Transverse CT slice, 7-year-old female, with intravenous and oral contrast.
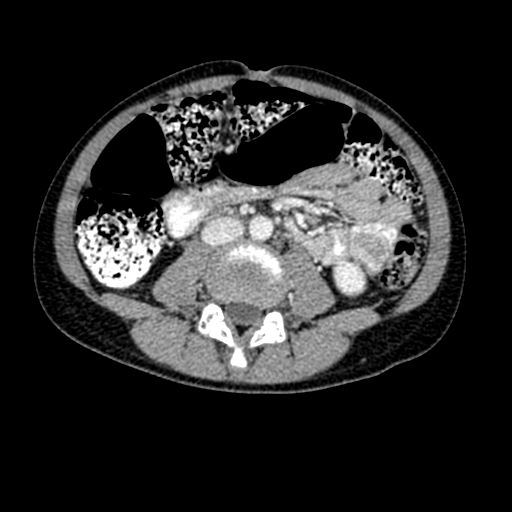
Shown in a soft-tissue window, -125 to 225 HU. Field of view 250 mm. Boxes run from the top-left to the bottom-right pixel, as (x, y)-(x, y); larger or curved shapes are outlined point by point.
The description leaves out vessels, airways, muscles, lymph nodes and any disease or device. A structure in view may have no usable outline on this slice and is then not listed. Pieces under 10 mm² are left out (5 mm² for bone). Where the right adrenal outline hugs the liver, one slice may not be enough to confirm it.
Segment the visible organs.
Large intestine: outline (234, 80) (282, 85) (347, 104) (372, 118) (393, 138) (421, 184) (429, 212) (426, 256) (419, 272) (407, 286) (390, 290) (380, 282) (379, 274) (402, 240) (401, 232) (412, 219) (411, 206) (403, 197) (335, 160) (305, 168) (284, 181) (270, 185) (255, 185) (232, 178) (199, 179) (176, 185) (159, 198) (165, 241) (150, 266) (132, 285) (126, 288) (107, 287) (86, 269) (76, 251) (74, 223) (84, 182) (101, 150) (148, 107); about 83.3 cm² on this slice. Small intestine at outline (329, 163) (349, 168) (399, 199) (409, 211) (397, 228) (393, 248) (377, 269) (371, 269) (357, 257) (349, 216) (317, 197) (285, 193) (235, 201) (219, 207) (181, 238) (173, 237) (168, 229) (162, 201) (174, 190) (206, 182) (272, 188) (302, 172); about 21.6 cm² on this slice. The left kidney is at (336, 263)-(363, 292); about 1.6 cm² on this slice. The skeleton is at outline (210, 305) (217, 306) (221, 310) (223, 315) (223, 322) (231, 333) (231, 345) (215, 337) (212, 337) (207, 333) (203, 333) (199, 329) (204, 309); (231, 349)-(245, 366); (249, 248)-(278, 271); (251, 312)-(284, 345). Outer skin contour: outline (216, 60) (237, 62) (258, 71) (301, 65) (339, 76) (394, 109) (436, 154) (461, 208) (466, 263) (457, 311) (444, 335) (429, 350) (375, 376) (336, 387) (294, 394) (239, 394) (190, 387) (128, 367) (76, 343) (49, 319) (34, 284) (34, 235) (42, 202) (64, 158) (100, 117) (128, 96) (174, 72).